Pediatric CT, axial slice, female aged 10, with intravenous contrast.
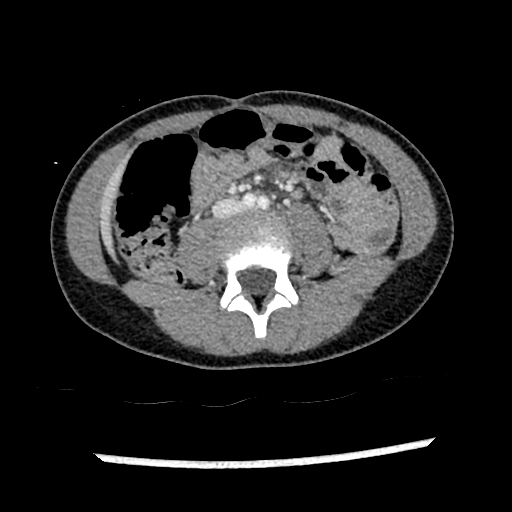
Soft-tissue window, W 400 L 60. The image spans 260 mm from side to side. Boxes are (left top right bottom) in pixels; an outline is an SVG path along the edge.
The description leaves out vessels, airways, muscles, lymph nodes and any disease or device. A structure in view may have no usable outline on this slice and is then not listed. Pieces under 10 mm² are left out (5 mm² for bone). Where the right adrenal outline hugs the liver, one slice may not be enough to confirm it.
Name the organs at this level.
Liver, large bowel and small bowel.
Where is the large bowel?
Outline M176 132L191 134L198 145L190 175V213L187 217L174 215L168 222L170 252L186 279L182 286L149 281L135 275L120 254L113 228L116 195L132 154L144 141Z; outline M235 108H248L258 112L263 118L265 136L252 143L245 150L239 151H215L202 144L198 138V128L212 116Z; outline M336 253H338L342 259L352 255L356 256L357 259L354 263L344 270L335 274H331L328 272V267Z; area 30.7 cm².
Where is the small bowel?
Outline M267 118L298 122L318 134L344 138L366 153L375 170L390 176L398 207V223L395 239L387 250L377 255H361L335 244L327 225L337 224L338 219L312 198V186L298 178V165L307 161L304 155L287 159L266 149L271 157L280 161L265 163L235 178L224 196L192 214L194 195L191 180L200 151L204 148L218 154L244 152L266 137Z; area 32.3 cm².
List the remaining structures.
- Liver: outline M135 143V146L127 156L125 161L110 207V237L113 251L117 260L116 262L110 255L101 234L100 209L106 185L125 153Z; area 2.6 cm²
- Bone: outline M262 242H273L277 248L283 246L282 252L289 253L286 273L298 299L295 304L289 307L283 306L273 310L267 317L266 334L263 337H256L251 318L240 310L229 311L226 306L224 308L221 306L220 301L228 284L226 265L228 255L238 253L244 246L258 245Z with a hole M253 264L270 268L277 274L274 288L279 292L261 315L253 310L240 293L241 287L235 276L238 270Z
- Body surface (skin): outline M273 90L316 94L365 110L401 133L433 167L451 207L453 239L445 270L424 305L404 325L371 345L325 361L288 367L228 370L190 367L139 353L91 328L75 313L62 292L50 244L56 200L77 160L109 128L159 102L194 95L240 99Z